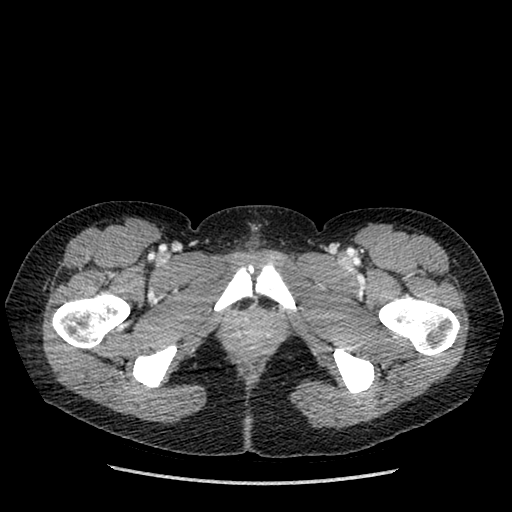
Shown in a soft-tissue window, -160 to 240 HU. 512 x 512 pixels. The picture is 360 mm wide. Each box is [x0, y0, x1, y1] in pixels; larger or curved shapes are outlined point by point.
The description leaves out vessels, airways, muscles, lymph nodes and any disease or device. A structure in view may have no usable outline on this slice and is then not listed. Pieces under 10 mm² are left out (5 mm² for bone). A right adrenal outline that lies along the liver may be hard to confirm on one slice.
Axial CT image, 16 y, female, IV and oral contrast given.
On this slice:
Right proximal femur at outline 103,295 110,295 123,300 129,308 128,315 109,329 93,347 78,347 69,343 53,325 53,317 57,310 67,303 94,299. The rectum is at [239, 338, 258, 360]. The left proximal femur is at outline 401,299 421,300 449,310 458,323 452,344 437,353 424,354 417,350 409,338 386,326 380,319 380,310 387,304. Other bones: [117, 322, 123, 328]; [133, 346, 175, 387]; outline 267,264 270,264 281,278 293,298 295,309 287,309 275,299 255,289 252,290 250,295 241,297 220,310 214,308 229,283 241,268 246,269 249,266 253,268 250,278 254,288 256,279 263,267; [334, 347, 373, 394]. Skin surface: outline 115,200 160,204 194,222 226,208 246,205 288,208 318,224 363,208 406,208 429,214 463,238 477,255 493,285 501,306 501,325 491,354 472,391 452,411 393,439 345,455 287,459 248,453 185,455 141,445 97,429 58,409 41,394 16,344 6,299 25,256 51,226 82,208.